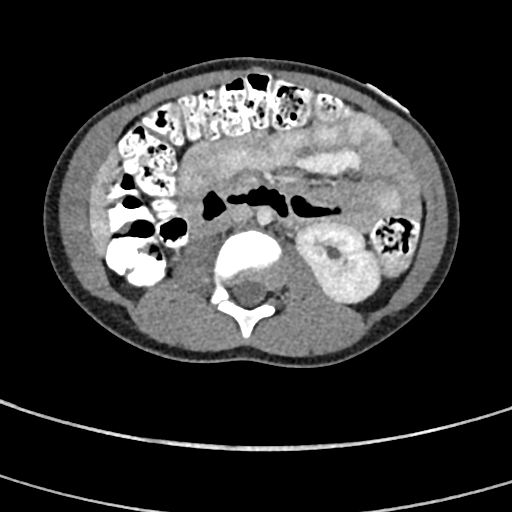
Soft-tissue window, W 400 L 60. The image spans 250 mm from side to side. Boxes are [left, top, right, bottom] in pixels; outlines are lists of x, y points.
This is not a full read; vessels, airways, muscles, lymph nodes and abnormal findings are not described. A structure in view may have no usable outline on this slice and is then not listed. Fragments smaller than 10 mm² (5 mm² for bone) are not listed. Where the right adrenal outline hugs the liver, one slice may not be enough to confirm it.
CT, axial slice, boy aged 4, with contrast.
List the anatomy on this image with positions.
| Organ or tissue | Where |
|---|---|
| Liver | outline 114,147 117,150 118,158 111,170 102,196 103,213 108,230 108,243 103,255 98,255 94,248 89,222 90,189 94,177 |
| Duodenum | outline 252,182 263,182 282,190 287,197 291,216 283,221 267,206 255,207 242,203 232,208 229,224 225,228 202,237 194,237 190,233 194,206 203,192 215,187 236,186 |
| Small bowel | outline 358,112 380,122 405,156 420,187 419,219 404,213 390,214 378,219 366,232 337,221 302,222 294,216 286,191 264,180 208,187 195,198 190,217 182,214 177,189 179,165 193,144 231,140 257,130 291,131 306,126 310,120 333,124 |
| Large bowel | outline 251,72 275,74 337,98 351,105 354,111 336,121 310,117 298,127 279,130 256,128 233,137 212,141 199,138 180,146 176,151 175,187 179,213 189,223 187,242 167,253 169,268 160,281 148,287 129,283 109,267 105,258 111,232 104,195 121,155 117,142 138,119 154,108; [370, 215, 420, 278] |
| Left kidney | outline 318,223 340,224 357,230 363,238 364,248 373,252 381,279 374,291 364,299 341,303 328,297 322,290 294,240 300,229 |
| Bone | outline 250,230 272,238 277,243 280,253 276,260 264,267 248,267 229,277 219,278 219,284 228,295 227,299 236,306 245,310 253,310 267,304 274,308 271,315 260,318 253,325 249,335 244,337 237,320 218,309 218,304 212,302 212,297 217,287 215,268 222,246 231,236 |
| Body surface (skin) | outline 221,58 302,62 374,86 397,100 420,123 449,168 457,194 459,228 455,252 441,285 407,323 354,357 321,367 282,367 252,361 193,363 161,357 124,341 94,320 67,292 52,266 44,236 44,200 56,162 74,134 99,110 130,90 173,70 |